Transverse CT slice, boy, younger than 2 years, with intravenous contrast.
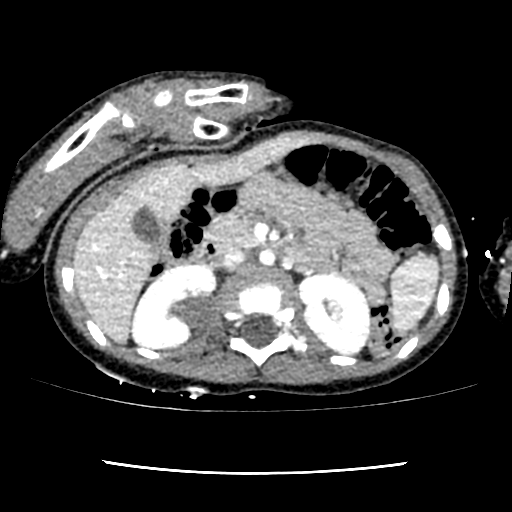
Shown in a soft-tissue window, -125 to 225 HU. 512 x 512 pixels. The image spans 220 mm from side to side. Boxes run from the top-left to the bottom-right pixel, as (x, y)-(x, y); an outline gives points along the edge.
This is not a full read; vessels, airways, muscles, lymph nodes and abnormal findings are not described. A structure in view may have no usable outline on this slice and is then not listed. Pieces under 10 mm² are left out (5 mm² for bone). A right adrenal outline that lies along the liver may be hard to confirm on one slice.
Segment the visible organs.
- Liver: outline (286, 137) (300, 137) (305, 141) (239, 181) (224, 185) (196, 184) (168, 222) (149, 204) (141, 203) (133, 208) (128, 226) (131, 233) (147, 246) (149, 264) (133, 303) (126, 341) (118, 343) (104, 333) (84, 307) (74, 280) (75, 253) (88, 220) (134, 182) (158, 168) (176, 163) (219, 162) (264, 142); 22.6 cm²
- Gallbladder: (129, 204)-(164, 251); 2.2 cm²
- Right kidney: outline (188, 264) (205, 265) (215, 275) (215, 286) (211, 292) (182, 292) (169, 306) (169, 313) (187, 325) (190, 333) (188, 339) (178, 347) (167, 349) (149, 349) (138, 345) (132, 337) (132, 321) (141, 298) (163, 272); 7.6 cm²
- Large intestine: outline (201, 185) (210, 188) (208, 209) (212, 217) (205, 229) (203, 239) (188, 263) (167, 267) (151, 281) (147, 280) (146, 275) (151, 255) (159, 252) (164, 247) (166, 230) (169, 224) (187, 197); outline (309, 142) (364, 150) (394, 167) (427, 212) (435, 252) (420, 251) (400, 257) (380, 243) (375, 224) (363, 211) (341, 205) (288, 175) (280, 164) (281, 156); outline (386, 302) (388, 302) (391, 306) (391, 326) (395, 330) (407, 331) (417, 326) (418, 329) (411, 338) (393, 353) (374, 358) (368, 348) (371, 327) (370, 307) (373, 305) (379, 306); 24.5 cm²
- Duodenum: (194, 239)-(227, 268); (209, 186)-(238, 217); 2.5 cm²
- Pancreas: (206, 214)-(258, 244); 2.2 cm²
- Spinal canal: (237, 313)-(279, 348)
- Small intestine: outline (263, 171) (286, 176) (318, 195) (345, 208) (359, 210) (366, 216) (375, 228) (375, 239) (400, 259) (389, 274) (391, 301) (371, 304) (345, 274) (323, 271) (305, 275) (294, 269) (295, 261) (290, 255) (276, 257) (275, 243) (281, 235) (280, 230) (237, 211) (240, 208) (239, 185); 19.2 cm²
- Left kidney: outline (326, 273) (338, 274) (349, 279) (367, 301) (369, 314) (367, 338) (362, 348) (352, 356) (333, 350) (314, 334) (304, 320) (306, 305) (300, 298) (299, 286) (308, 276); 8.1 cm²
- Spleen: outline (422, 253) (435, 257) (438, 263) (437, 282) (433, 297) (417, 323) (407, 329) (398, 329) (393, 325) (391, 276) (407, 259); 5.1 cm²
- Bones: outline (106, 104) (112, 105) (117, 110) (118, 115) (107, 120) (89, 142) (70, 159) (54, 169) (48, 170) (46, 167) (47, 164) (62, 145); (62, 268)-(72, 289); (88, 322)-(105, 344); (122, 115)-(132, 126); (140, 349)-(156, 357); (155, 92)-(170, 105); (186, 84)-(247, 105); (194, 118)-(226, 138); (228, 313)-(236, 318); outline (284, 333) (287, 333) (294, 338) (302, 338) (305, 344) (305, 348) (297, 349) (290, 345) (282, 350) (270, 354) (262, 362) (257, 363) (245, 353) (234, 349) (230, 344) (234, 338) (239, 338) (253, 348) (261, 349) (269, 345) (277, 337); outline (265, 284) (273, 286) (279, 290) (279, 304) (282, 309) (289, 308) (292, 310) (293, 315) (287, 324) (279, 323) (269, 313) (261, 311) (245, 312) (242, 310) (240, 306) (241, 293) (248, 288); (332, 356)-(353, 365); (399, 339)-(416, 357); (434, 226)-(451, 248); (438, 286)-(449, 312)
- Skin surface: outline (164, 70) (227, 70) (252, 75) (273, 88) (297, 116) (381, 140) (410, 154) (445, 195) (475, 262) (483, 261) (498, 241) (510, 232) (511, 278) (507, 299) (510, 303) (497, 309) (477, 299) (470, 300) (447, 338) (420, 365) (390, 383) (347, 395) (314, 397) (257, 392) (215, 397) (199, 387) (168, 394) (129, 385) (101, 371) (64, 336) (43, 290) (36, 283) (1, 281) (0, 239) (4, 212) (1, 205) (22, 157) (55, 124) (117, 84)